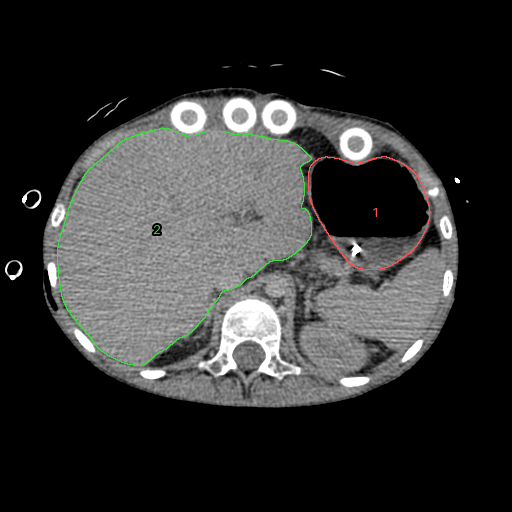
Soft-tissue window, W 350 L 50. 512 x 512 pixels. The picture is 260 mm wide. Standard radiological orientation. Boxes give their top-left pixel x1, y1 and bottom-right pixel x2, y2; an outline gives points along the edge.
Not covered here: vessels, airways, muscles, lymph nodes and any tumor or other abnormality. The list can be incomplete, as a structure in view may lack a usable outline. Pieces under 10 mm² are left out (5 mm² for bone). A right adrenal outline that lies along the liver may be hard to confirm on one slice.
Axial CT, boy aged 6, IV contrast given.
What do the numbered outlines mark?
1: stomach
2: liver
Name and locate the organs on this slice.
Spinal canal: outline [244, 341, 256, 342, 260, 344, 264, 349, 264, 359, 258, 366, 252, 368, 243, 368, 239, 366, 234, 360, 233, 349, 239, 343]. Liver: outline [159, 128, 169, 128, 187, 136, 205, 131, 252, 134, 297, 144, 311, 157, 300, 167, 304, 182, 301, 207, 309, 213, 311, 235, 288, 258, 270, 261, 240, 285, 223, 291, 205, 317, 187, 335, 145, 364, 134, 365, 101, 351, 67, 310, 60, 291, 57, 247, 68, 207, 87, 170, 122, 140]. Spleen at outline [430, 247, 438, 253, 437, 291, 425, 324, 405, 347, 396, 350, 379, 340, 338, 326, 317, 312, 316, 300, 322, 291, 344, 284, 376, 290]. Stomach at outline [325, 156, 354, 163, 386, 156, 403, 163, 416, 174, 430, 213, 421, 239, 408, 254, 380, 269, 357, 268, 346, 260, 319, 221, 309, 198, 309, 167]. Pancreas at outline [317, 251, 330, 254, 342, 259, 351, 268, 351, 273, 346, 277, 340, 278, 328, 275, 318, 270, 314, 263, 315, 253]. Right adrenal gland: x1=193 y1=320 x2=208 y2=339. Left adrenal gland at x1=304 y1=286 x2=314 y2=317. The left kidney is at outline [314, 322, 333, 326, 355, 337, 366, 350, 367, 356, 365, 361, 355, 369, 341, 372, 330, 371, 317, 365, 304, 352, 299, 335, 300, 330, 306, 324]. The skeleton is at x1=48 y1=263 x2=56 y2=285; x1=52 y1=206 x2=64 y2=225; x1=75 y1=330 x2=94 y2=351; x1=141 y1=370 x2=164 y2=379; outline [248, 299, 263, 302, 274, 312, 280, 328, 278, 361, 283, 364, 286, 362, 294, 364, 297, 367, 297, 373, 286, 373, 279, 376, 262, 372, 259, 367, 265, 359, 265, 351, 258, 342, 251, 339, 245, 339, 234, 347, 232, 357, 238, 367, 234, 372, 228, 370, 216, 376, 207, 369, 202, 370, 198, 367, 200, 360, 211, 360, 220, 350, 223, 337, 222, 327, 229, 309, 236, 303]; x1=341 y1=377 x2=368 y2=386; x1=402 y1=340 x2=421 y2=361; x1=440 y1=217 x2=451 y2=238; x1=443 y1=271 x2=452 y2=295. Outer skin contour: outline [222, 87, 280, 94, 306, 104, 381, 120, 411, 142, 441, 181, 457, 233, 454, 298, 432, 345, 414, 365, 392, 381, 349, 399, 300, 407, 239, 407, 183, 401, 142, 391, 107, 375, 88, 361, 59, 327, 48, 293, 42, 242, 51, 206, 77, 158, 103, 133, 138, 114, 187, 92].